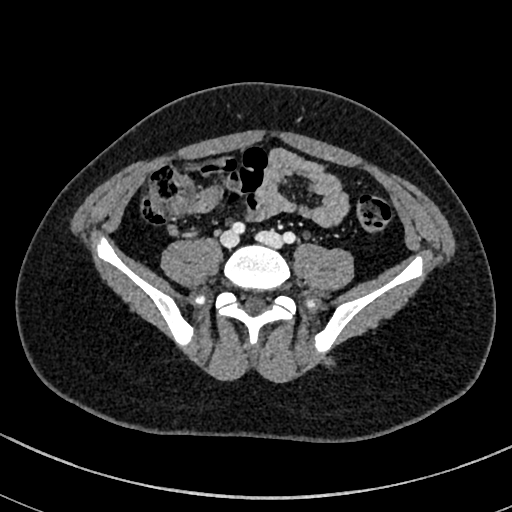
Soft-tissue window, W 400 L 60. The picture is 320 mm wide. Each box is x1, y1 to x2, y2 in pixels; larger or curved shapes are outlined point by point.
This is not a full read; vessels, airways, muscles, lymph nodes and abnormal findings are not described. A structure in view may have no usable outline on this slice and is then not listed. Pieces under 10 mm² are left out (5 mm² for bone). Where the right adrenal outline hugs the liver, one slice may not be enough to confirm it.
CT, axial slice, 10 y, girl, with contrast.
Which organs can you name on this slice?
Large bowel and small bowel.
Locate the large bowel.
Outline [165, 162, 172, 162, 178, 172, 188, 175, 195, 184, 194, 191, 173, 201, 172, 210, 174, 214, 173, 221, 177, 226, 177, 230, 180, 233, 198, 231, 197, 235, 191, 237, 171, 236, 164, 224, 149, 224, 140, 214, 139, 194, 142, 186, 151, 172]; x1=356 y1=192 x2=393 y2=233.
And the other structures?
- Small bowel: outline [213, 184, 219, 184, 224, 191, 219, 203, 215, 208, 204, 214, 188, 214, 179, 219, 177, 218, 173, 207, 175, 200, 189, 196]; outline [253, 145, 259, 145, 265, 151, 274, 146, 286, 148, 305, 160, 322, 164, 327, 172, 340, 180, 349, 195, 350, 207, 343, 220, 334, 227, 326, 228, 303, 215, 284, 211, 247, 222, 244, 218, 245, 198, 225, 186, 227, 172, 205, 176, 199, 171, 188, 171, 184, 165, 190, 160, 229, 155, 240, 164, 243, 150] with a hole [298, 174, 310, 179, 308, 189, 311, 192, 324, 197, 320, 206, 310, 208, 291, 202, 278, 191, 284, 177]
- Bone: outline [102, 238, 107, 241, 115, 254, 131, 271, 173, 300, 180, 315, 193, 330, 190, 340, 187, 343, 181, 344, 175, 339, 158, 307, 147, 293, 127, 274, 98, 255, 97, 247]; outline [224, 292, 233, 294, 235, 297, 234, 302, 237, 304, 237, 307, 253, 318, 261, 315, 265, 311, 270, 310, 274, 305, 276, 305, 275, 299, 279, 296, 286, 296, 290, 298, 295, 305, 295, 311, 289, 319, 277, 319, 264, 323, 258, 330, 256, 341, 251, 343, 248, 327, 241, 320, 219, 313, 219, 308, 216, 307, 216, 299]; x1=224 y1=246 x2=289 y2=288; outline [418, 256, 422, 260, 422, 269, 419, 276, 391, 287, 366, 304, 342, 328, 328, 349, 324, 351, 319, 351, 317, 349, 315, 346, 316, 335, 326, 327, 339, 306, 363, 297, 389, 283]
- Body surface (skin): outline [238, 82, 318, 88, 368, 107, 398, 128, 430, 160, 455, 192, 481, 240, 495, 296, 495, 325, 489, 353, 476, 380, 456, 400, 417, 423, 362, 441, 316, 443, 258, 437, 160, 435, 136, 431, 96, 417, 60, 397, 36, 374, 18, 332, 16, 286, 30, 241, 54, 200, 94, 158, 158, 108, 199, 90]